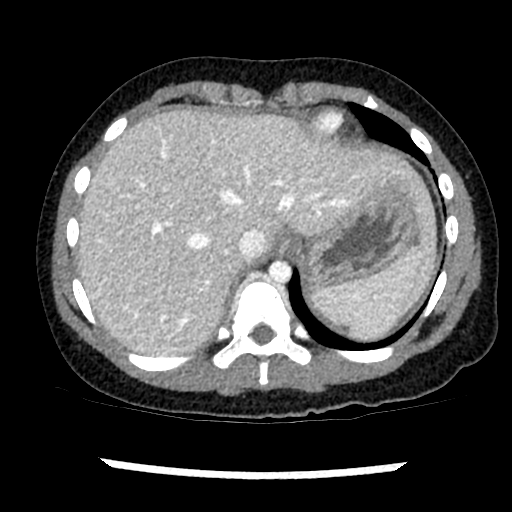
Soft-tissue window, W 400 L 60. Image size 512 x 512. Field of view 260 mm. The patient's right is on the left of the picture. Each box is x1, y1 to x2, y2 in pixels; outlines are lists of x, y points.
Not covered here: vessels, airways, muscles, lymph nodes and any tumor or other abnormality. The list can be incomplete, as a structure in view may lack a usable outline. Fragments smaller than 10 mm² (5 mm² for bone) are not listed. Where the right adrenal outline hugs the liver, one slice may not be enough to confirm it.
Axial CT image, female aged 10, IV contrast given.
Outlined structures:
| Label | Position |
|---|---|
| Liver | outline [171, 111, 278, 116, 298, 122, 314, 142, 354, 140, 402, 158, 423, 183, 435, 222, 434, 263, 419, 298, 411, 307, 403, 307, 418, 262, 418, 217, 397, 189, 385, 186, 315, 236, 281, 231, 268, 245, 261, 230, 245, 229, 237, 239, 239, 256, 245, 262, 231, 283, 215, 331, 199, 347, 175, 355, 152, 355, 132, 350, 121, 343, 98, 317, 80, 274, 79, 242, 84, 203, 92, 178, 113, 145, 140, 122] |
| Spinal canal | x1=252 y1=325 x2=273 y2=344 |
| Esophagus | x1=274 y1=235 x2=302 y2=260 |
| Left lung | outline [295, 274, 297, 275, 297, 279, 299, 282, 299, 292, 301, 295, 301, 298, 303, 301, 303, 303, 305, 305, 307, 310, 309, 312, 309, 313, 323, 327, 326, 328, 330, 332, 332, 332, 335, 335, 349, 342, 352, 342, 359, 346, 363, 346, 364, 345, 375, 345, 378, 343, 382, 343, 384, 341, 386, 341, 388, 339, 390, 339, 394, 336, 395, 337, 393, 339, 383, 344, 380, 344, 379, 345, 374, 345, 368, 348, 356, 348, 355, 349, 341, 349, 339, 347, 331, 347, 328, 345, 325, 345, 323, 343, 321, 343, 319, 341, 317, 341, 310, 334, 304, 322, 296, 314, 296, 312, 292, 307, 292, 303, 290, 300, 290, 281]; outline [352, 104, 357, 104, 372, 110, 394, 122, 407, 134, 412, 142, 423, 153, 426, 161, 423, 162, 411, 153, 373, 137, 366, 130, 361, 121, 351, 109] |
| Stomach | outline [387, 188, 396, 190, 412, 209, 418, 230, 416, 242, 372, 273, 312, 287, 304, 263, 306, 244] |
| Heart | x1=307 y1=105 x2=345 y2=140 |
| Spleen | outline [414, 246, 417, 247, 415, 266, 401, 306, 406, 311, 399, 322, 386, 333, 374, 337, 353, 337, 349, 335, 346, 326, 330, 321, 313, 304, 311, 294, 315, 290, 377, 274] |
| Bones | x1=66 y1=218 x2=79 y2=246; outline [75, 279, 77, 279, 80, 282, 86, 293, 94, 318, 94, 322, 90, 321, 84, 315, 75, 299, 72, 289, 72, 283]; x1=74 y1=167 x2=90 y2=193; x1=104 y1=118 x2=126 y2=141; x1=129 y1=354 x2=187 y2=371; outline [253, 282, 264, 282, 277, 290, 289, 315, 289, 337, 309, 353, 310, 358, 307, 363, 298, 363, 286, 354, 278, 352, 269, 355, 242, 353, 223, 368, 214, 363, 214, 356, 234, 337, 232, 326, 239, 295, 248, 284] with a hole [260, 321, 268, 324, 277, 334, 271, 341, 261, 346, 247, 336]; x1=220 y1=330 x2=229 y2=338; x1=259 y1=362 x2=267 y2=384; x1=295 y1=326 x2=306 y2=337; x1=339 y1=348 x2=391 y2=362; x1=364 y1=96 x2=377 y2=108; x1=411 y1=128 x2=431 y2=153; outline [442, 272, 445, 272, 446, 274, 446, 284, 431, 311, 427, 315, 424, 315, 436, 281]; x1=438 y1=173 x2=453 y2=198; x1=445 y1=215 x2=458 y2=243 |
| Skin surface | outline [197, 56, 260, 60, 327, 57, 362, 62, 408, 84, 446, 119, 479, 168, 497, 227, 497, 331, 481, 358, 438, 390, 418, 399, 280, 419, 229, 419, 150, 411, 100, 393, 73, 371, 50, 330, 37, 278, 36, 241, 48, 184, 75, 133, 111, 93, 150, 68] |